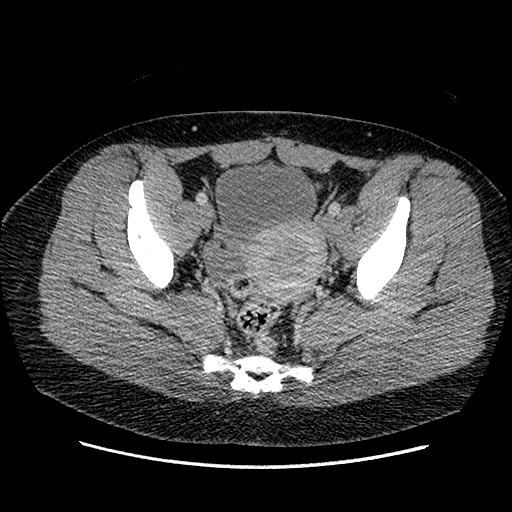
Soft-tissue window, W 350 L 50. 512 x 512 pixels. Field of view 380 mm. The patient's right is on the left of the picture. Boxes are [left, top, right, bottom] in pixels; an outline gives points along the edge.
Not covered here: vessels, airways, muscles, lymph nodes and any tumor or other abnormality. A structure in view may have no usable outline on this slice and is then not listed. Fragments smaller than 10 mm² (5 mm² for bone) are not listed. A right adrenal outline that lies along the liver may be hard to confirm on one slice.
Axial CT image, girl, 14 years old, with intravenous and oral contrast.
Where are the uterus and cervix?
Outline 304,220 313,222 325,241 325,264 310,292 287,302 272,301 257,290 250,276 246,264 248,247 256,236 269,228.
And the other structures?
- Urinary bladder: outline 256,165 287,166 302,171 309,178 315,194 314,211 306,218 279,220 262,227 245,246 239,269 224,281 215,279 206,271 202,248 220,227 215,195 218,179 227,170
- Large intestine: outline 239,275 243,275 249,280 252,290 259,297 265,301 277,304 280,308 281,315 269,333 269,337 275,344 273,349 268,353 260,351 254,341 235,324 240,303 229,290 228,284
- Bones: outline 137,180 143,185 146,210 154,230 170,249 173,256 173,273 170,280 163,287 157,286 148,279 129,248 127,220 128,211 132,206 129,203 128,193 132,183; outline 208,355 221,357 224,364 230,363 230,366 238,369 241,367 241,364 236,363 236,360 255,356 268,358 275,364 281,366 282,368 277,371 279,374 286,372 288,368 301,367 310,368 313,377 308,383 294,375 288,374 280,380 281,387 277,391 264,391 260,389 255,393 243,388 234,389 231,386 231,382 233,381 235,374 230,369 224,368 209,372 204,369 205,358 with a hole 247,369 256,372 261,370 272,371 273,373 264,380 257,382 245,373; outline 401,197 405,197 409,201 410,207 405,226 405,247 400,266 372,299 366,299 361,296 357,286 358,262 389,224
- Skin surface: outline 224,110 308,112 399,128 460,155 497,188 510,219 510,293 487,363 470,394 455,412 385,437 344,445 301,449 208,445 164,441 125,431 75,411 37,387 18,349 1,293 1,220 6,212 55,165 99,136 162,116